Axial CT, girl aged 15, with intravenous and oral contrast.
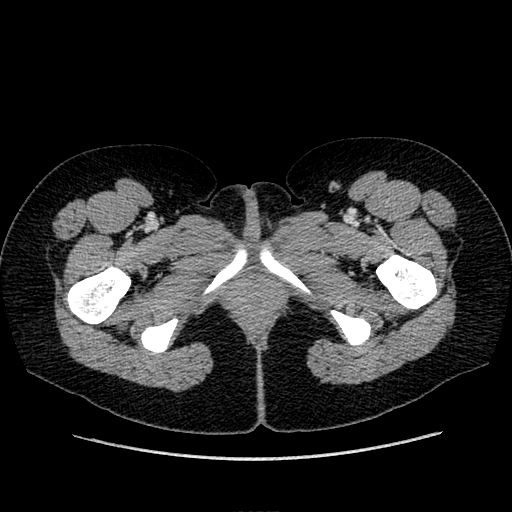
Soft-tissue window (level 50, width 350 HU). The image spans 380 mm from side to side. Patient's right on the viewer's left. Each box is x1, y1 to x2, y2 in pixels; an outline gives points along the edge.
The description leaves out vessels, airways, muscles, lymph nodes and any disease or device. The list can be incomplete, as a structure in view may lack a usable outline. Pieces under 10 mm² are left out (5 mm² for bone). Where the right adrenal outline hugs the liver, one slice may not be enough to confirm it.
Structures:
Upper right femur: x1=68 y1=267 x2=130 y2=323; area 12.8 cm²
Upper left femur: x1=376 y1=255 x2=436 y2=308; area 11.5 cm²
Remaining bones: outline [174, 318, 177, 320, 176, 325, 170, 336, 166, 348, 162, 352, 154, 352, 144, 347, 141, 335, 147, 328, 159, 326]; outline [241, 250, 243, 250, 245, 254, 245, 262, 241, 268, 235, 274, 223, 281, 212, 290, 206, 291, 206, 289, 217, 274, 229, 265]; outline [265, 251, 268, 252, 280, 265, 287, 268, 308, 290, 306, 291, 294, 285, 285, 278, 270, 271, 261, 259, 261, 256]; outline [332, 310, 335, 310, 353, 318, 361, 318, 367, 322, 370, 326, 368, 337, 360, 344, 351, 344, 332, 315]
Body surface (skin): outline [367, 136, 413, 140, 451, 158, 480, 187, 510, 236, 509, 297, 493, 349, 481, 366, 447, 381, 407, 405, 368, 421, 321, 431, 280, 433, 260, 428, 234, 435, 180, 433, 129, 421, 59, 389, 28, 369, 14, 338, 2, 297, 0, 249, 27, 196, 57, 165, 94, 148, 157, 144, 194, 155, 225, 185, 279, 182, 293, 164, 313, 148, 335, 140]